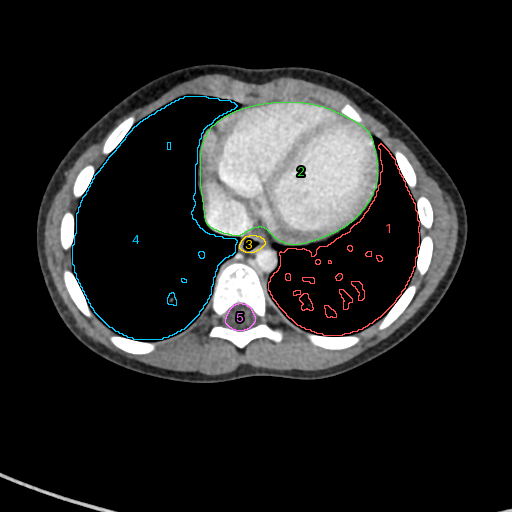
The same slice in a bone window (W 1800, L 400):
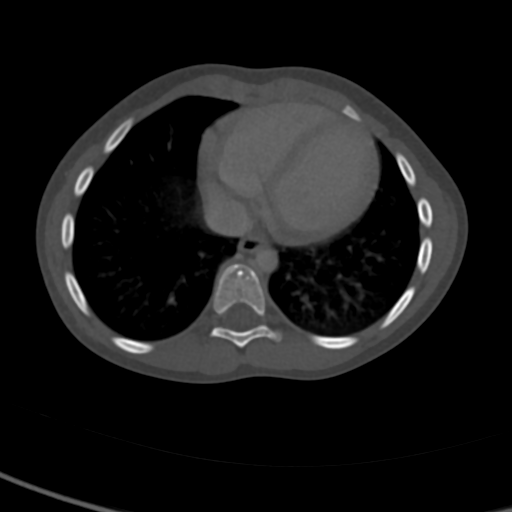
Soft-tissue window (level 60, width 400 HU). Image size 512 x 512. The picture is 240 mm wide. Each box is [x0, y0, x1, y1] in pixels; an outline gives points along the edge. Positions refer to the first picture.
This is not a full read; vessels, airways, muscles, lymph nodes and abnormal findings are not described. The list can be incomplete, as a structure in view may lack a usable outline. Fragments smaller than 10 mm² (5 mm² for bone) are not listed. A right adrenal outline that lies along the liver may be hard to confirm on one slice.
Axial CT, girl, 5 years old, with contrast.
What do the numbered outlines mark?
1: left lung
2: heart
3: esophagus
4: right lung
5: spinal canal
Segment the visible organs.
Right lung: outline 184,96 230,100 237,105 216,118 201,134 195,165 195,205 191,212 206,232 235,238 235,252 217,266 207,302 184,329 162,339 133,339 109,327 94,312 76,278 72,264 76,213 94,175 132,128
Heart: outline 271,102 310,103 338,112 363,126 369,132 375,149 377,181 364,208 344,227 305,243 284,243 260,226 240,235 223,233 210,227 204,217 200,153 207,131 236,110
Spinal canal: [225, 303, 255, 330]
Esophagus: [239, 235, 265, 252]
Left lung: outline 380,143 395,159 417,211 419,246 411,276 395,302 362,329 342,335 323,335 305,329 286,315 268,290 270,277 280,265 279,252 287,248 304,248 313,256 319,246 326,246 360,220 380,183 with a hole 352,281 362,285 364,297 361,300 with a hole 340,289 352,299 346,309 343,308 with a hole 304,293 312,304 311,310 301,308 303,303 299,298
Skeleton: [61, 213, 73, 248]; outline 67,271 72,274 81,290 85,299 89,315 86,315 71,298 64,280 64,274; [73, 166, 93, 196]; [103, 118, 133, 153]; [111, 337, 153, 354]; outline 259,325 265,325 272,331 278,332 281,335 279,341 263,336 254,338 244,346 240,347 229,339 210,335 215,327 222,327 237,332 241,332 255,328; [214, 264, 264, 315]; [310, 336, 357, 349]; [342, 105, 360, 121]; outline 411,286 415,288 415,291 404,310 389,325 384,328 380,328 382,322 391,309 405,291; [396, 152, 416, 186]; [417, 197, 432, 227]; [417, 237, 432, 273]
Outer skin contour: outline 209,64 246,68 312,68 344,78 373,95 396,114 453,181 466,215 466,240 461,261 434,309 410,334 388,350 352,369 321,378 256,376 217,382 188,382 148,375 108,360 78,339 61,318 42,274 36,240 40,205 56,168 77,140 130,94 176,70